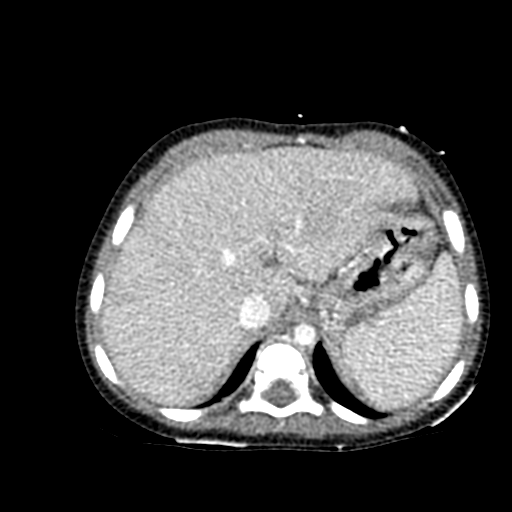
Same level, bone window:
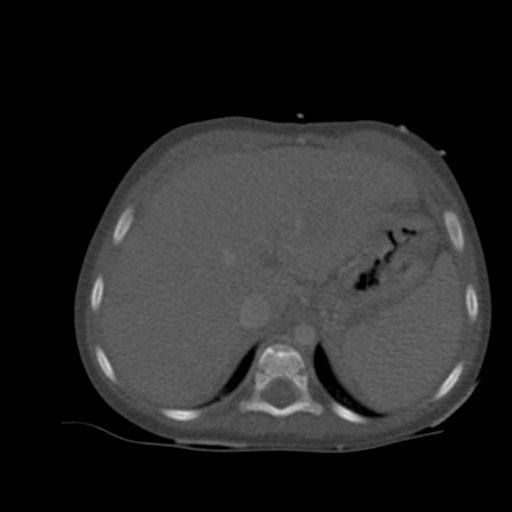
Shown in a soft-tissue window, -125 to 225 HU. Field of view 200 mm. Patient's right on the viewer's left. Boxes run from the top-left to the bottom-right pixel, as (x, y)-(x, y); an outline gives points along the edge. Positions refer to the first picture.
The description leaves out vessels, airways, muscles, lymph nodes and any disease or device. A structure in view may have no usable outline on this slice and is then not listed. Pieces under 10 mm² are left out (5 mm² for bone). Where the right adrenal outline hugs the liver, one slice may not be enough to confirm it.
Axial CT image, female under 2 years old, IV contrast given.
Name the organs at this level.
Liver, right lung, vertebral canal, left lung, stomach and spleen.
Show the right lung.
Outline (254, 346) (255, 351) (253, 359) (243, 378) (232, 390) (225, 393) (223, 392) (223, 386) (238, 363) (247, 351).
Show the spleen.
Outline (445, 251) (453, 262) (461, 298) (461, 331) (457, 350) (441, 377) (422, 396) (398, 408) (379, 407) (363, 393) (353, 378) (342, 354) (341, 339) (353, 326) (377, 316) (413, 292) (428, 277) (438, 256).
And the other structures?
- Liver: outline (276, 147) (317, 147) (372, 154) (405, 174) (416, 186) (415, 197) (411, 201) (390, 201) (330, 277) (320, 283) (297, 278) (283, 315) (271, 325) (245, 335) (227, 375) (211, 392) (197, 400) (179, 403) (160, 401) (139, 392) (117, 370) (104, 334) (105, 304) (114, 268) (136, 224) (161, 188) (186, 166) (219, 154)
- Vertebral canal: (268, 380)-(294, 404)
- Left lung: outline (319, 346) (323, 350) (337, 381) (358, 403) (368, 409) (371, 412) (370, 414) (360, 413) (340, 402) (324, 386) (318, 376) (314, 363) (314, 355) (317, 347)
- Stomach: outline (407, 214) (422, 214) (436, 227) (437, 242) (428, 270) (410, 290) (381, 309) (355, 321) (342, 320) (319, 300) (318, 295) (359, 261) (389, 222)
- Bone: (90, 274)-(104, 311); (95, 346)-(118, 382); (112, 206)-(133, 244); (161, 408)-(201, 421); outline (273, 344) (287, 345) (300, 353) (307, 371) (308, 394) (322, 408) (318, 415) (309, 411) (296, 411) (278, 417) (264, 411) (242, 411) (240, 409) (240, 403) (248, 401) (254, 393) (255, 373) (259, 369) (257, 366) (258, 352) with a hole (278, 377) (290, 380) (300, 395) (296, 401) (283, 408) (277, 408) (259, 396) (260, 392); (332, 403)-(365, 423); (432, 361)-(463, 400); (443, 211)-(464, 251); (465, 284)-(478, 321)
- Body surface (skin): outline (229, 116) (290, 123) (379, 121) (414, 133) (442, 155) (463, 194) (479, 237) (489, 283) (491, 319) (485, 354) (474, 386) (441, 418) (416, 436) (349, 452) (235, 452) (210, 442) (181, 448) (122, 416) (92, 384) (76, 341) (74, 301) (84, 256) (110, 198) (137, 158) (161, 136) (185, 124)